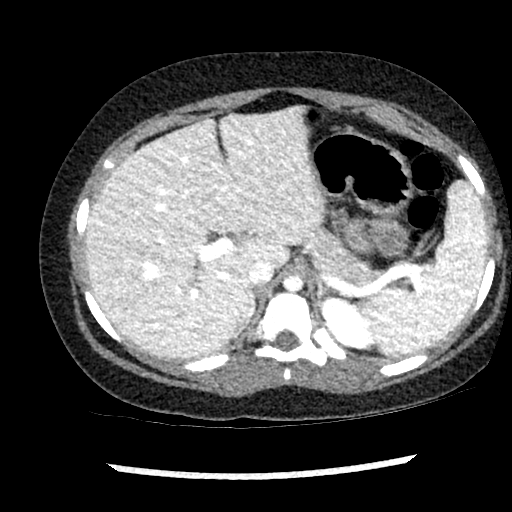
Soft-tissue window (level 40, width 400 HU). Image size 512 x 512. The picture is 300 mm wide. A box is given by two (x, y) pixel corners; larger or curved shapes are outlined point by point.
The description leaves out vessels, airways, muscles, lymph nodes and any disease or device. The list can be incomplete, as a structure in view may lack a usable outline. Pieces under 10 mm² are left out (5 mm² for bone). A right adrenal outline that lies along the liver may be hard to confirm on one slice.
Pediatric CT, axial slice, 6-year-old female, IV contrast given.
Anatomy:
[{"structure": "spinal canal", "location": ["(272, 330)-(299, 351)"]},
{"structure": "liver", "location": ["outline (295, 106) (304, 108) (308, 155) (325, 201) (323, 217) (312, 234) (293, 247) (287, 260) (263, 286) (247, 295) (249, 307) (241, 325) (218, 350) (196, 357) (167, 358) (154, 355) (125, 337) (98, 303) (86, 261) (89, 214) (108, 178) (145, 145) (209, 119) (215, 123) (217, 144) (225, 159) (220, 132) (222, 116) (271, 113)"], "area": "about 144.0 cm² on this slice"},
{"structure": "spleen", "location": ["outline (457, 179) (466, 180) (475, 188) (487, 222) (487, 253) (475, 299) (459, 323) (437, 343) (402, 357) (383, 355) (377, 350) (372, 320) (355, 302) (388, 286) (412, 291) (422, 287) (420, 274) (433, 264) (436, 247) (445, 238) (447, 188)"], "area": "about 36.8 cm² on this slice"},
{"structure": "stomach", "location": ["outline (340, 131) (356, 132) (385, 142) (405, 160) (410, 195) (402, 219) (409, 243) (405, 253) (399, 257) (387, 257) (376, 247) (370, 233) (369, 212) (350, 193) (331, 197) (320, 187) (310, 158) (312, 146) (321, 137)"], "area": "about 26.3 cm² on this slice"},
{"structure": "pancreas", "location": ["outline (320, 225) (332, 233) (357, 258) (370, 263) (372, 269) (381, 269) (383, 272) (370, 284) (363, 287) (355, 287) (341, 278) (316, 270) (312, 266) (303, 244) (309, 240)"], "area": "about 8.2 cm² on this slice"},
{"structure": "small intestine", "location": ["outline (333, 204) (342, 205) (350, 212) (358, 212) (365, 216) (371, 243) (377, 255) (377, 261) (370, 262) (354, 253) (345, 245) (333, 230) (328, 221) (328, 209)"], "area": "about 5.7 cm² on this slice"},
{"structure": "large intestine", "location": ["(305, 106)-(320, 123)", "outline (404, 139) (413, 139) (425, 144) (439, 157) (443, 164) (445, 179) (441, 188) (441, 208) (437, 220) (427, 230) (416, 231) (406, 219) (405, 211) (412, 197) (413, 186) (409, 164) (398, 147)"], "area": "about 10.7 cm² on this slice"},
{"structure": "right adrenal gland", "location": ["outline (249, 295) (252, 295) (255, 301) (254, 312) (246, 326) (236, 336) (245, 323) (251, 308)"]},
{"structure": "left adrenal gland", "location": ["(317, 285)-(331, 302)"]},
{"structure": "left kidney", "location": ["(321, 296)-(377, 349)"], "area": "about 6.8 cm² on this slice"},
{"structure": "skeleton", "location": ["(76, 200)-(88, 232)", "outline (88, 293) (92, 295) (95, 299) (110, 325) (117, 334) (117, 338) (110, 335) (100, 325) (93, 315) (86, 300) (86, 294)", "(104, 161)-(112, 167)", "(187, 354)-(227, 371)", "outline (279, 294) (295, 294) (302, 298) (307, 305) (312, 321) (311, 333) (313, 334) (321, 328) (325, 329) (344, 352) (344, 357) (338, 359) (329, 356) (320, 365) (302, 357) (290, 361) (280, 361) (273, 357) (258, 355) (257, 350) (265, 346) (287, 352) (301, 343) (297, 335) (287, 328) (279, 331) (271, 339) (267, 339) (259, 331) (260, 323) (270, 301)", "(284, 370)-(289, 377)", "outline (413, 356) (423, 356) (425, 359) (418, 366) (401, 373) (387, 375) (383, 373) (381, 370) (384, 366) (388, 364) (399, 362)", "outline (460, 157) (466, 159) (473, 166) (479, 175) (483, 183) (483, 191) (481, 193) (476, 189) (464, 171) (459, 160)", "outline (490, 261) (493, 263) (493, 276) (491, 284) (481, 304) (477, 307) (476, 302) (478, 292) (482, 282) (484, 271) (487, 264)"]},
{"structure": "outer skin contour", "location": ["outline (297, 50) (360, 54) (406, 68) (448, 94) (474, 124) (487, 148) (510, 213) (510, 298) (486, 363) (466, 383) (434, 401) (356, 419) (212, 422) (148, 411) (114, 397) (71, 356) (54, 325) (42, 289) (38, 256) (40, 228) (48, 195) (62, 162) (98, 110) (125, 86) (150, 72) (211, 54)"]}]